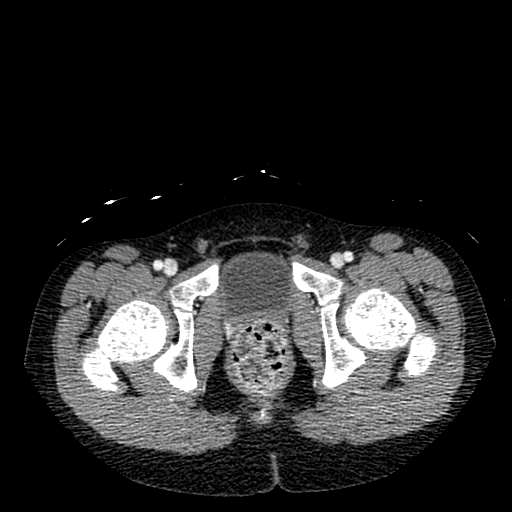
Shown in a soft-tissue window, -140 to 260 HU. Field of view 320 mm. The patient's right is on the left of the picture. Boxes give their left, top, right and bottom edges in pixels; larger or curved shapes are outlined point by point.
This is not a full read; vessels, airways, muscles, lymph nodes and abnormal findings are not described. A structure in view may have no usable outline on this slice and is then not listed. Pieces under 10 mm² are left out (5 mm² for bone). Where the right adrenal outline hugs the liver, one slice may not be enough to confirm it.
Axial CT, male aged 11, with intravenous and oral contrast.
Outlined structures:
[{"structure": "right femoral head", "location": ["outline (133, 299) (150, 302) (165, 314) (169, 323) (165, 344) (155, 356) (149, 359) (132, 363) (111, 361) (112, 371) (101, 372) (92, 359) (92, 354) (98, 346) (100, 332) (113, 312) (124, 302)"]},
{"structure": "urinary bladder", "location": ["outline (249, 252) (272, 254) (286, 264) (293, 283) (292, 303) (287, 312) (259, 310) (236, 318) (224, 314) (220, 295) (220, 277) (223, 267) (239, 255)"]},
{"structure": "rectum", "location": ["outline (262, 318) (277, 322) (285, 329) (293, 356) (289, 381) (277, 394) (269, 398) (252, 397) (240, 390) (231, 380) (227, 369) (227, 347) (231, 334) (243, 324)"]},
{"structure": "left femoral head", "location": ["outline (369, 288) (379, 288) (392, 294) (409, 311) (415, 321) (416, 331) (423, 337) (425, 343) (417, 357) (409, 357) (408, 345) (394, 352) (382, 352) (365, 348) (350, 337) (345, 325) (346, 308) (356, 294)"]},
{"structure": "other bones", "location": ["outline (86, 354) (89, 354) (91, 356) (93, 364) (101, 373) (110, 374) (113, 372) (115, 374) (117, 379) (112, 383) (117, 387) (115, 390) (105, 390) (98, 388) (94, 386) (91, 381) (87, 378) (83, 369) (83, 362)", "outline (214, 264) (218, 267) (216, 288) (209, 295) (197, 295) (191, 304) (194, 332) (192, 361) (197, 384) (193, 389) (184, 391) (174, 387) (164, 376) (154, 371) (153, 366) (154, 362) (179, 340) (180, 325) (174, 312) (176, 307) (172, 302) (173, 298) (170, 291) (175, 284) (196, 276)", "outline (294, 262) (327, 274) (342, 283) (336, 299) (338, 305) (335, 310) (338, 334) (352, 346) (360, 349) (365, 356) (364, 363) (356, 367) (346, 381) (332, 388) (327, 387) (322, 382) (326, 363) (325, 342) (321, 329) (322, 306) (318, 296) (313, 291) (303, 291) (296, 285) (293, 280) (292, 264)", "outline (427, 337) (434, 342) (434, 358) (430, 361) (426, 369) (420, 374) (409, 375) (408, 370) (405, 367) (405, 362) (408, 358) (415, 359) (422, 353) (426, 344) (425, 339)"]},
{"structure": "skin surface", "location": ["outline (247, 202) (288, 204) (353, 224) (398, 226) (428, 232) (459, 255) (477, 285) (493, 333) (493, 348) (479, 379) (453, 417) (424, 447) (378, 479) (331, 491) (291, 493) (276, 489) (246, 497) (187, 495) (151, 487) (122, 473) (89, 449) (54, 412) (28, 371) (26, 343) (36, 304) (48, 278) (64, 259) (92, 244) (149, 236) (215, 208)"]}]